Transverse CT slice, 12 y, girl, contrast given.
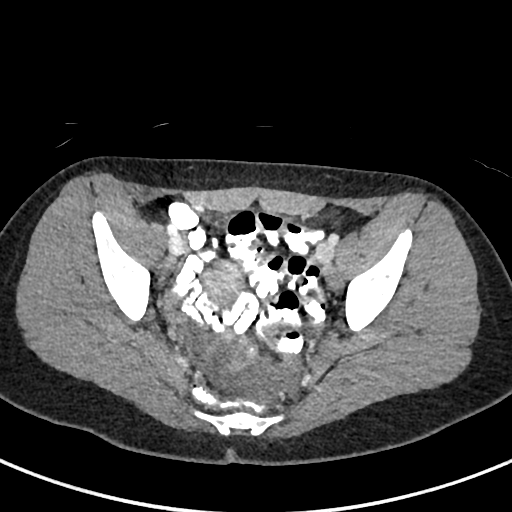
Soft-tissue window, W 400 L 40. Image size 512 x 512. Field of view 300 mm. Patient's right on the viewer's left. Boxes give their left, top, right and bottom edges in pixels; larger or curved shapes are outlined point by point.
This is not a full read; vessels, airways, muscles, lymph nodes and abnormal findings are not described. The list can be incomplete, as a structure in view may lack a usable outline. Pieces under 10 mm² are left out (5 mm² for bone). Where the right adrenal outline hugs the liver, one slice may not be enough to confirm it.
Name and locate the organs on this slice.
[{"structure": "gonad (ovary)", "location": ["left=161, top=291, right=187, bottom=333"]},
{"structure": "small intestine", "location": ["outline (176, 200) (188, 204) (221, 245) (222, 255) (201, 272) (201, 280) (209, 296) (216, 303) (226, 305) (244, 289) (249, 289) (259, 301) (256, 316) (241, 333) (215, 337) (202, 331) (188, 318) (173, 292) (178, 269) (188, 252) (188, 243) (171, 221) (167, 210) (168, 205)"]},
{"structure": "rectum", "location": ["outline (196, 369) (201, 372) (205, 382) (214, 391) (222, 394) (242, 395) (259, 399) (268, 405) (267, 410) (264, 413) (245, 411) (213, 412) (198, 406) (193, 401) (189, 390) (190, 377)"]},
{"structure": "uterus and cervix", "location": ["left=202, top=259, right=242, bottom=303"]},
{"structure": "large intestine", "location": ["outline (248, 207) (277, 212) (325, 231) (325, 236) (314, 248) (314, 258) (327, 296) (327, 319) (310, 359) (299, 368) (282, 363) (257, 338) (253, 328) (260, 312) (260, 300) (224, 243) (224, 226) (228, 217)"]},
{"structure": "bones", "location": ["outline (96, 212) (100, 212) (104, 216) (118, 245) (149, 273) (148, 300) (145, 311) (138, 320) (131, 319) (122, 311) (105, 282) (92, 226) (92, 218)", "outline (196, 412) (215, 417) (223, 417) (243, 412) (259, 418) (272, 418) (280, 416) (281, 419) (270, 424) (262, 432) (256, 435) (252, 434) (250, 428) (236, 427) (230, 427) (228, 429) (229, 433) (224, 434) (221, 433) (210, 421) (197, 416) (195, 413)", "outline (407, 229) (411, 232) (412, 240) (393, 295) (367, 325) (359, 330) (353, 330) (348, 324) (345, 311) (347, 289) (350, 282) (375, 265) (390, 250) (398, 236)"]},
{"structure": "skin surface", "location": ["outline (98, 156) (315, 164) (406, 174) (438, 186) (473, 218) (510, 271) (510, 397) (443, 431) (401, 447) (339, 461) (284, 467) (202, 465) (133, 453) (3, 403) (0, 399) (1, 225) (53, 175) (75, 162)"]}]